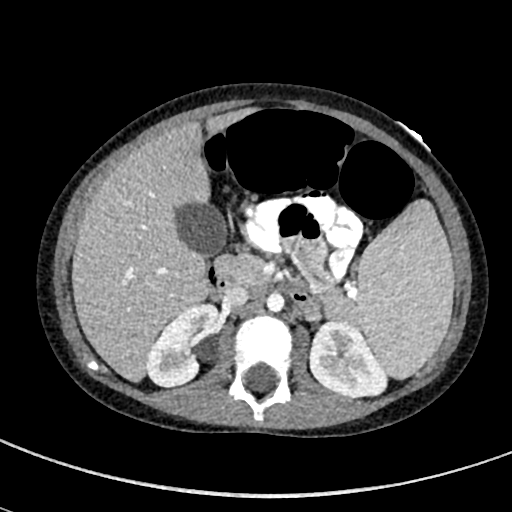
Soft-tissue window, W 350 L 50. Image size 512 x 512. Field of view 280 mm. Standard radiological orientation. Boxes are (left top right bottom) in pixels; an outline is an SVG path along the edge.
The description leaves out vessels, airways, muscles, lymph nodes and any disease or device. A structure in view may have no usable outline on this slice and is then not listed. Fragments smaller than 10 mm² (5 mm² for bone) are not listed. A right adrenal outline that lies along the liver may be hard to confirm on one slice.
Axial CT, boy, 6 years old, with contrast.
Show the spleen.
Outline M419 199L432 206L447 242L453 271L452 307L445 335L435 352L413 374L397 379L385 371L359 327V265L366 247Z.
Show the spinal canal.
At (244 364 275 392).
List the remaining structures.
Liver: outline M192 121L199 122V154L207 173L210 196L205 201L178 203L172 208L170 217L178 242L203 260L207 295L182 309L166 324L147 352L145 374L133 382L96 352L80 325L72 288L76 238L89 200L122 159L174 126Z; outline M251 106L261 107L215 130L210 131L206 129L204 126V121L207 118Z
Gallbladder: (173 202 226 256)
Pancreas: (236 253 264 276); (322 288 358 325)
Duodenum: outline M223 254L233 255L235 257V267L246 276L264 281L266 285L265 292L261 295L255 296L252 295L247 288L235 284L228 287L217 300L211 299L205 278L206 264L209 259Z
Small intestine: outline M305 191L326 192L363 222V231L343 277L320 296L323 317L316 321L305 319L288 293L290 283L304 280L297 265L282 251L260 248L245 226L244 208L248 204L293 197Z
Large intestine: outline M265 108L323 112L353 127L352 145L363 140L381 142L413 171L415 184L411 195L394 215L374 220L353 210L340 195L337 183L327 190L308 188L288 194H260L242 188L227 168L223 171L208 169L201 153L203 142L214 132Z
Right kidney: outline M201 303L213 305L217 309L218 315L212 324L205 328H198L189 337V350L198 363L197 372L190 380L180 385L172 387L158 385L151 379L147 371L150 349L178 314L188 307Z
Left kidney: outline M332 321L352 326L359 332L387 377L385 388L380 393L366 396L344 395L328 388L314 376L310 369L312 343L321 327Z
Bones: outline M261 316H268L280 321L290 336V349L287 354L288 365L285 371L289 399L283 403L275 402L265 406L261 411L262 418L256 419L251 406L243 399H235L230 393V388L236 378L239 361L236 358L240 352L236 348L237 335L244 323Z with a hole M258 360L265 361L274 367L281 376V381L273 396L260 405L243 389L240 379V374Z
Skin surface: outline M250 82L323 88L360 100L387 114L421 137L450 173L473 213L485 251L488 274L487 310L481 335L456 380L433 402L406 419L358 435L316 439L263 433L171 431L131 419L94 399L68 375L50 347L38 311L36 267L44 226L69 179L111 136L156 106L196 90Z